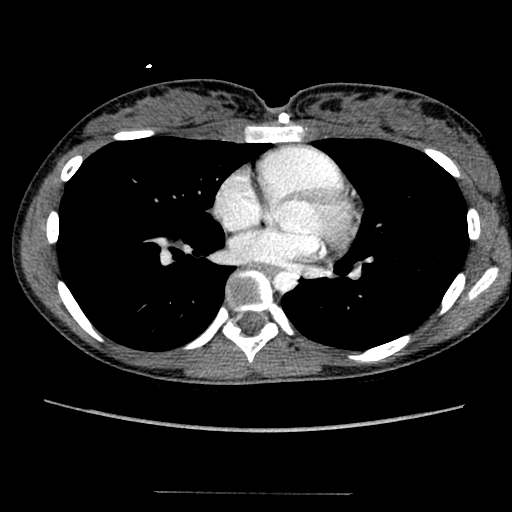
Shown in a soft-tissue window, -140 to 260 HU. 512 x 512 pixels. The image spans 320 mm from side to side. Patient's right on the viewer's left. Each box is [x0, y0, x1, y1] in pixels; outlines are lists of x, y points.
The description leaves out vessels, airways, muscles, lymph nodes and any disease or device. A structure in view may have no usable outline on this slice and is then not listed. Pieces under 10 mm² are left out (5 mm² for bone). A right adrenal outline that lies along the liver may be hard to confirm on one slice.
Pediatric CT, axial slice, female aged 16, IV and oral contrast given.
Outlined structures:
The vertebral canal is at [240, 312, 262, 333]. Right lung: outline 143,138 267,145 264,151 236,167 219,184 213,201 204,210 221,227 223,244 220,247 195,255 195,248 181,236 154,235 141,241 142,244 157,246 159,264 164,268 179,261 173,253 178,250 184,256 232,269 223,284 223,298 203,330 180,345 155,351 119,343 101,331 70,290 58,257 60,205 69,180 86,160 105,146. Left lung: outline 332,138 381,140 416,150 453,179 465,203 467,248 459,270 436,307 406,333 364,349 349,349 311,339 292,322 282,305 284,295 301,280 348,278 355,282 362,276 362,267 376,260 372,255 356,259 344,275 334,269 342,264 339,262 356,240 366,202 338,162 314,144 with a hole 377,221 388,224 382,234 373,228. Heart: outline 288,144 311,146 328,155 345,175 358,201 359,219 349,245 340,255 325,263 291,267 256,260 231,240 215,211 218,191 235,170 268,150. Esophagus: [260, 265, 278, 274]. Right breast at outline 196,79 224,81 250,90 261,100 262,114 255,118 192,126 129,127 84,139 76,135 76,127 81,121 120,96 155,84. The left breast is at outline 321,84 400,89 422,94 452,108 473,125 489,146 503,182 501,195 491,197 482,192 463,167 438,147 392,131 302,118 289,110 289,102 297,92. The bone is at [46, 212, 58, 242]; outline 59,282 62,282 68,289 82,313 89,322 92,329 101,338 101,340 96,339 89,334 69,312 60,297 58,291; outline 76,156 81,157 81,163 68,179 63,180 61,178 61,171 67,162; [114, 130, 152, 139]; outline 221,308 224,308 227,312 227,318 218,327 213,335 205,343 197,347 187,348 186,347 189,344 201,336 209,328 218,315; outline 229,321 239,328 239,334 242,337 257,336 264,326 268,323 275,324 277,328 277,333 270,338 254,354 253,359 249,361 244,351 223,332 224,326; outline 260,273 263,274 269,282 272,291 271,301 284,314 288,325 292,331 290,334 285,331 276,321 273,314 268,308 260,311 249,309 241,310 238,308 244,305 260,303 262,301 258,289 258,283 254,275; [246, 125, 302, 142]; outline 404,336 407,336 408,340 400,349 379,360 362,361 355,360 350,357 354,355 361,355 372,348 386,344 388,342 391,342; outline 427,149 438,151 449,158 457,168 459,175 455,176 446,170 426,152; outline 459,274 462,274 464,276 463,288 450,307 441,313 444,295; [467, 209, 480, 239]; outline 491,268 497,269 495,278 486,288 470,299 470,291 483,275. The body surface (skin) is at outline 188,78 210,78 239,84 273,105 282,104 301,90 317,84 378,84 425,94 458,112 484,137 502,174 502,191 510,214 508,299 485,324 449,349 401,369 352,379 243,386 173,383 126,373 86,354 42,316 18,281 12,260 12,233 20,202 48,154 92,110 136,88.